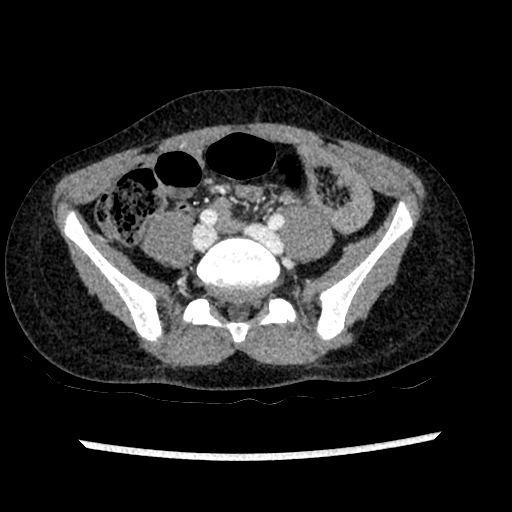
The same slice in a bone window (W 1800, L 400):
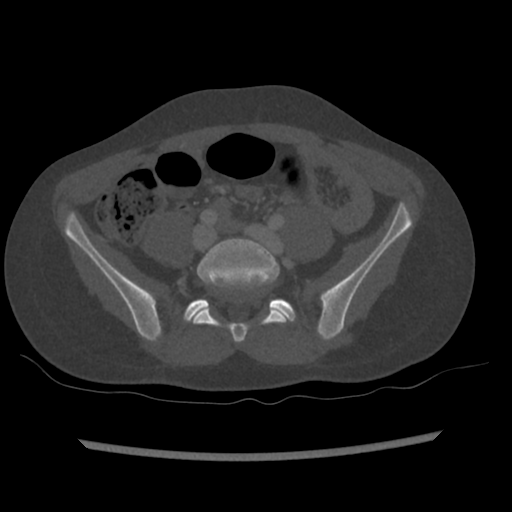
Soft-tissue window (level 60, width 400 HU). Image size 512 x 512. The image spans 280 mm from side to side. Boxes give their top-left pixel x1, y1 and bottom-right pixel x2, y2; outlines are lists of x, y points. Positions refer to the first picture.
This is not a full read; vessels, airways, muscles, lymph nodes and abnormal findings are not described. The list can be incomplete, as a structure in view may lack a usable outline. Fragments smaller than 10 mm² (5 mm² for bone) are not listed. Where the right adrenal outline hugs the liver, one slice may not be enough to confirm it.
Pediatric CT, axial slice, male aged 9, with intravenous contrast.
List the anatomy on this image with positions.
[{"structure": "small intestine", "location": ["outline [173, 149, 184, 149, 197, 153, 205, 169, 202, 184, 188, 198, 170, 199, 166, 195, 153, 166, 152, 159, 157, 153]", "outline [221, 196, 225, 197, 231, 203, 232, 216, 244, 223, 244, 227, 242, 230, 234, 233, 217, 232, 216, 224, 218, 221, 218, 211, 209, 204, 213, 200]", "outline [236, 184, 256, 185, 263, 189, 263, 193, 256, 202, 252, 203, 243, 198, 238, 198, 235, 196, 234, 186]", "outline [300, 143, 315, 144, 336, 154, 366, 179, 373, 192, 374, 209, 370, 220, 362, 228, 349, 234, 340, 233, 313, 205, 304, 202, 279, 202, 279, 196, 284, 190, 300, 190, 306, 185, 304, 169, 296, 150, 296, 146] with a hole [319, 167, 330, 169, 335, 174, 338, 185, 349, 188, 350, 197, 344, 205, 331, 209, 320, 199, 314, 172]"], "area": "21.7 cm²"},
{"structure": "large intestine", "location": ["outline [146, 163, 151, 166, 166, 203, 160, 211, 147, 220, 138, 243, 128, 247, 121, 246, 108, 239, 99, 229, 94, 220, 93, 205, 120, 175]", "x1=175 y1=200 x2=191 y2=211", "outline [237, 130, 271, 141, 277, 150, 278, 158, 285, 153, 293, 154, 302, 171, 303, 185, 296, 189, 285, 186, 275, 164, 267, 174, 244, 182, 233, 181, 211, 170, 204, 160, 206, 147, 221, 136]"], "area": "23.3 cm²"},
{"structure": "bones", "location": ["outline [71, 212, 74, 213, 84, 233, 100, 254, 120, 273, 153, 296, 161, 328, 160, 334, 154, 340, 149, 340, 138, 332, 131, 313, 119, 292, 91, 258, 65, 234, 65, 221]", "outline [197, 299, 205, 299, 207, 301, 210, 309, 210, 314, 221, 325, 215, 326, 206, 323, 194, 324, 191, 321, 186, 321, 183, 318, 187, 306, 192, 301]", "outline [232, 238, 252, 240, 265, 247, 279, 267, 275, 279, 260, 285, 254, 284, 251, 287, 239, 284, 220, 286, 205, 282, 197, 273, 199, 263, 213, 246]", "x1=226 y1=322 x2=248 y2=342", "outline [277, 298, 283, 299, 291, 305, 295, 314, 294, 320, 287, 320, 284, 323, 261, 323, 261, 321, 269, 313, 270, 300]", "outline [400, 202, 405, 205, 409, 212, 412, 224, 385, 249, 357, 287, 348, 306, 343, 328, 333, 337, 324, 339, 317, 331, 318, 322, 322, 314, 321, 294, 351, 273, 375, 249, 388, 230]"]},
{"structure": "skin surface", "location": ["outline [256, 86, 285, 86, 318, 96, 377, 134, 419, 155, 446, 181, 467, 220, 474, 260, 469, 298, 448, 339, 426, 358, 378, 379, 307, 381, 251, 391, 201, 391, 163, 384, 104, 384, 75, 377, 48, 362, 33, 347, 18, 323, 2, 276, 2, 257, 10, 228, 37, 178, 58, 160, 115, 134, 176, 98, 203, 90]"]}]